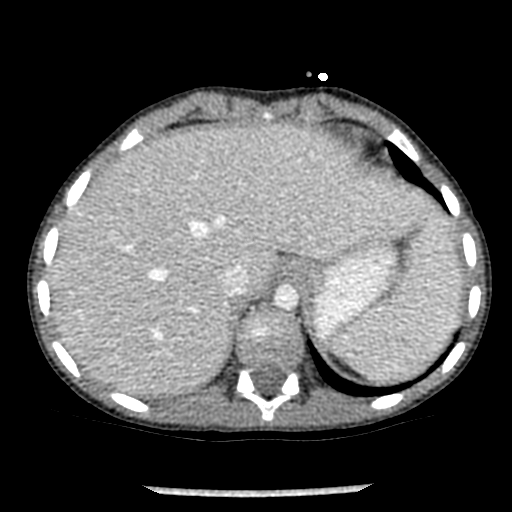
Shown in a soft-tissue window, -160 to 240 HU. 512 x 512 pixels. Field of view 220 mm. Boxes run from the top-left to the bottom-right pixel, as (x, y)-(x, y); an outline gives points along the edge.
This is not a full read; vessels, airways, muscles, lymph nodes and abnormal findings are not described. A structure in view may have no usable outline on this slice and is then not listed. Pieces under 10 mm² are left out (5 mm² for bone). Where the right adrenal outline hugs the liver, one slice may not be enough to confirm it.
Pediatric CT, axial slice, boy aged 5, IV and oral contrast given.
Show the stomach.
Outline (379, 245) (399, 247) (397, 270) (388, 289) (328, 337) (315, 337) (313, 315) (325, 269) (358, 248).
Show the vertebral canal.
Outline (263, 366) (273, 366) (279, 369) (284, 377) (280, 389) (272, 395) (268, 395) (259, 391) (254, 382) (255, 372).
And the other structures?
- Liver: outline (260, 124) (299, 126) (322, 132) (370, 166) (388, 172) (420, 191) (447, 217) (427, 217) (398, 237) (379, 236) (357, 241) (330, 258) (293, 251) (280, 253) (267, 291) (237, 304) (226, 359) (206, 382) (191, 391) (165, 396) (144, 395) (92, 378) (62, 342) (52, 306) (56, 255) (72, 210) (111, 163) (138, 146) (185, 130)
- Esophagus: outline (285, 256) (295, 256) (304, 260) (307, 263) (309, 267) (309, 277) (304, 284) (296, 285) (288, 282) (283, 282) (277, 277) (276, 269) (278, 261) (280, 258)
- Left lung: outline (316, 356) (318, 356) (337, 375) (345, 380) (365, 388) (366, 390) (362, 393) (347, 393) (333, 387) (321, 375) (316, 363); outline (396, 151) (403, 153) (417, 167) (421, 176) (428, 184) (427, 188) (408, 180) (402, 174) (393, 158) (393, 153)
- Heart: outline (326, 123) (351, 126) (375, 134) (380, 139) (383, 145) (390, 166) (388, 168) (382, 167) (366, 159) (343, 140) (332, 133) (326, 127)
- Spleen: outline (433, 220) (447, 224) (457, 251) (461, 269) (459, 322) (442, 350) (421, 372) (400, 381) (378, 381) (339, 357) (330, 346) (346, 329) (393, 296) (404, 274) (412, 241) (421, 228)
- Bone: (37, 280)-(49, 315); (43, 228)-(58, 264); (52, 342)-(79, 376); (66, 171)-(89, 209); (111, 393)-(147, 411); (121, 129)-(142, 150); outline (242, 371) (246, 371) (251, 380) (253, 386) (253, 390) (251, 392) (266, 402) (270, 402) (275, 398) (285, 394) (282, 391) (282, 387) (291, 374) (294, 374) (297, 378) (298, 391) (274, 409) (271, 419) (264, 419) (262, 417) (263, 413) (258, 405) (237, 389) (240, 374); (372, 394)-(402, 409); (388, 129)-(418, 160); (441, 185)-(459, 215); (442, 342)-(464, 372); (463, 233)-(476, 266); (468, 286)-(480, 317)
- Body surface (skin): outline (315, 83) (352, 91) (398, 117) (441, 162) (467, 199) (485, 238) (491, 269) (489, 312) (468, 362) (442, 389) (412, 409) (370, 425) (333, 431) (168, 431) (117, 419) (89, 404) (49, 364) (36, 338) (28, 306) (30, 252) (41, 220) (58, 189) (75, 167) (118, 126) (161, 99) (208, 86) (279, 89)